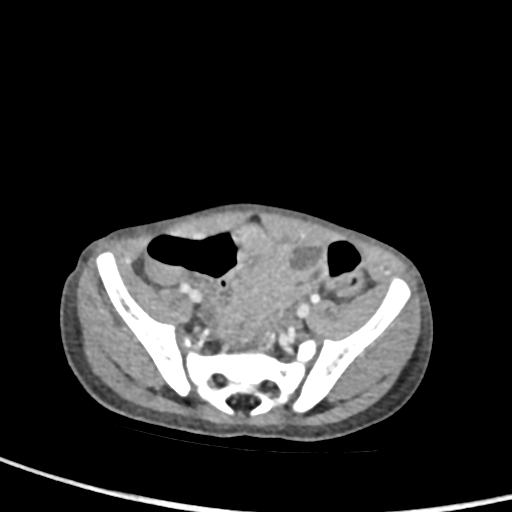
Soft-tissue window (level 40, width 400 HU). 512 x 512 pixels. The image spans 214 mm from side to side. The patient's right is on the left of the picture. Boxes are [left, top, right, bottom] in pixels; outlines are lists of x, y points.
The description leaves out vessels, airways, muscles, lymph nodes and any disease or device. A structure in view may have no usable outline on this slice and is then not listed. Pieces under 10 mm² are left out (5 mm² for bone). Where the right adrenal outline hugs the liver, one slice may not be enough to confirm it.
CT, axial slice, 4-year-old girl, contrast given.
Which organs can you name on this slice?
Small intestine and large intestine.
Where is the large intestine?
Outline 226,229 231,229 239,240 244,261 225,291 205,294 186,282 163,286 146,276 143,266 144,248 157,233 165,231 179,236 197,237; [325, 238, 365, 297]; 12.6 cm².
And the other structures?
- Small intestine: outline 249,221 257,222 281,240 323,243 324,275 321,283 292,303 258,341 250,346 231,348 214,336 210,326 199,318 198,310 205,296 226,292 242,269 246,253 235,228; 15.3 cm²
- Bones: outline 106,252 113,256 121,280 132,299 152,319 174,327 176,345 190,387 185,395 179,394 164,379 152,357 112,303 96,261 101,254; outline 308,340 314,342 315,351 303,363 304,372 297,386 287,395 285,401 273,405 263,413 251,413 262,399 247,391 236,391 227,396 224,401 232,413 222,411 200,395 198,386 188,371 187,357 190,352 200,356 259,353 285,364 296,362 300,345 with a hole 214,372 224,374 233,382 220,390 209,388 206,380 with a hole 263,379 270,379 279,386 282,392 279,398 271,400 258,392 256,386; outline 395,278 402,280 409,289 409,296 395,317 348,364 319,401 304,411 294,409 294,404 319,357 324,341 341,340 362,327 377,311
- Skin surface: outline 230,203 266,204 317,216 350,232 383,242 412,263 427,292 433,335 425,372 401,407 377,423 343,437 320,442 289,442 214,438 155,427 122,417 88,394 66,358 59,320 64,285 79,257 93,242 116,230 163,222 203,208